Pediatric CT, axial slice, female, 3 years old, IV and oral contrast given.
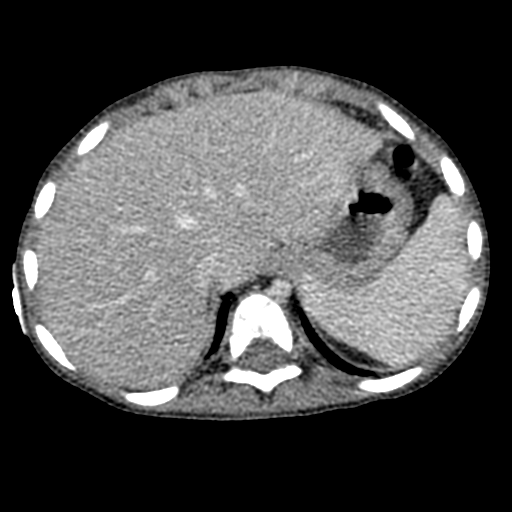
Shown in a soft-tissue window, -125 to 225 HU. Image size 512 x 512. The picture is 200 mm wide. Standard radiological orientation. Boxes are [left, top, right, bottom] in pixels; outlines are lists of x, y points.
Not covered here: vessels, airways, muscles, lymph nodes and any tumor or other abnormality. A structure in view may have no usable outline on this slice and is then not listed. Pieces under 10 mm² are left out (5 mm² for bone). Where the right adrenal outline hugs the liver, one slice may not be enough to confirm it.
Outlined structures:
Liver: outline 252,91 289,93 343,112 373,130 379,136 379,148 363,164 320,228 305,237 273,240 261,269 247,281 219,294 211,342 184,380 170,387 133,390 86,375 53,338 38,311 39,241 58,190 104,139 125,126 187,102. Right lung at [215, 301, 228, 342]. Vertebral canal: [244, 341, 280, 371]. The stomach is at outline 372,167 397,176 405,185 411,201 409,228 389,259 370,277 352,285 271,270 269,255 272,249 277,244 302,242 317,234 336,213 362,173. Spleen: outline 440,194 454,203 465,239 466,259 459,301 449,326 436,345 415,361 394,367 323,329 304,308 297,287 303,282 318,283 333,292 343,293 363,286 408,245 428,219. The left lung is at outline 304,321 307,322 320,341 334,355 357,371 349,372 337,367 332,363 310,339 304,327. Large bowel at [385, 140, 419, 180]. Bone at [23, 251, 37, 287]; [35, 183, 55, 217]; outline 38,326 42,326 46,329 60,347 65,358 73,367 72,368 69,368 61,364 45,348 37,334 36,329; [78, 123, 107, 153]; [127, 387, 176, 405]; outline 293,365 299,369 299,373 291,378 284,379 278,382 269,390 261,389 246,382 236,382 228,380 224,377 227,373 234,369 245,372 250,371 261,375 265,375 274,370 282,369; [230, 294, 292, 356]; outline 414,368 418,368 420,371 409,381 393,389 376,392 369,391 361,387 362,383 365,381 380,380; [379, 104, 413, 137]; [441, 158, 464, 194]; [458, 288, 479, 330]; [467, 222, 481, 258]. Body surface (skin) at outline 254,66 305,66 360,80 406,106 447,143 475,189 489,240 489,285 477,326 457,358 423,387 406,395 347,409 277,419 200,421 150,417 113,407 59,377 36,352 18,320 12,297 12,268 22,223 36,185 54,155 91,118 113,102 155,82 181,74.